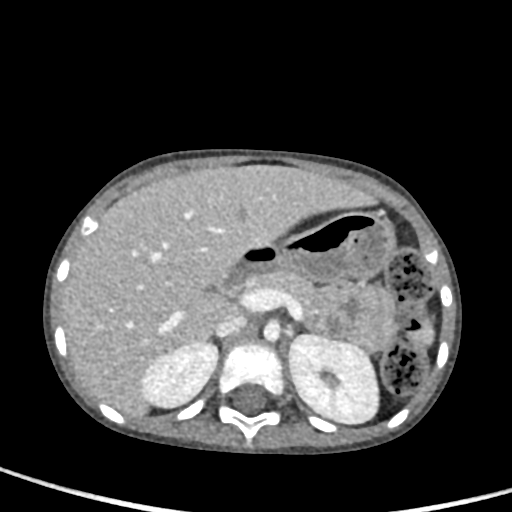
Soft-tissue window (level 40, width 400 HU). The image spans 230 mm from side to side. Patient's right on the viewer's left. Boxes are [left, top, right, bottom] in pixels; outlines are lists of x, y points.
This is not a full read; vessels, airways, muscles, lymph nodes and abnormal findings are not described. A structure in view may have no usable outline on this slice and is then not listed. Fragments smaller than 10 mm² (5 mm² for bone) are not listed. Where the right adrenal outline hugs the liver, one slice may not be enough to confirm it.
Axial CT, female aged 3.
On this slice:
Liver: outline 230,165 274,165 313,172 353,186 379,202 314,213 273,240 246,247 204,290 226,298 238,307 239,313 218,323 207,337 191,339 155,354 143,366 138,377 139,393 150,410 142,417 129,417 93,395 79,380 70,362 63,300 74,261 109,210 128,193 175,174; 72.0 cm². Right kidney at outline 196,341 210,341 217,347 218,360 209,380 193,399 180,406 164,409 150,404 144,398 140,387 141,377 146,367 160,354; 7.7 cm². Duodenum: outline 261,244 274,244 287,269 271,271 250,279 240,288 235,296 231,298 221,293 217,289 216,283 223,272 247,249 254,245; 3.9 cm². Spinal canal: outline 245,384 256,384 265,389 267,393 267,403 262,411 254,414 247,414 239,411 233,405 232,397 234,391 238,387. Pancreas: outline 280,272 287,272 304,278 314,286 315,299 308,309 304,309 294,298 289,295 271,287 259,288 252,292 246,291 245,287 253,280 262,276; 2.7 cm². The stomach is at outline 349,212 377,216 395,230 395,247 377,273 328,282 306,277 286,264 280,250 284,238; 12.2 cm². Left kidney at outline 301,334 350,342 366,353 373,367 379,398 377,411 370,419 358,424 340,423 318,414 302,400 288,367 290,343; 12.8 cm². The small intestine is at outline 347,282 380,284 392,297 395,316 384,345 376,355 368,354 353,341 312,332 305,328 302,322 304,314 316,302 318,286; [410, 318, 435, 349]; 10.6 cm². The large intestine is at outline 401,246 415,248 426,257 435,286 426,307 426,325 408,335 415,344 426,349 429,372 421,387 406,396 389,392 379,377 380,359 397,316 396,303 386,283 384,269; 11.6 cm². Bones at [56, 329, 65, 353]; [58, 262, 69, 279]; [83, 218, 96, 233]; [101, 405, 122, 422]; [179, 401, 202, 419]; outline 223,408 229,408 249,418 264,413 274,413 277,415 278,420 274,424 262,425 249,438 235,424 224,421 221,418 220,411; outline 251,346 262,348 274,356 279,365 278,376 281,383 279,390 271,391 262,383 251,380 244,380 227,390 222,389 221,380 225,374 226,362 230,354 236,348; [311, 418, 333, 431]; [389, 411, 406, 426]; [427, 252, 436, 261]; [438, 344, 447, 365]; [441, 287, 451, 305]. Skin surface at outline 221,148 304,152 363,164 401,185 439,234 459,285 459,346 451,373 439,396 425,415 401,435 364,449 319,455 262,455 175,447 136,439 110,429 81,408 63,385 44,336 43,300 50,262 69,225 104,185 134,164 170,152.